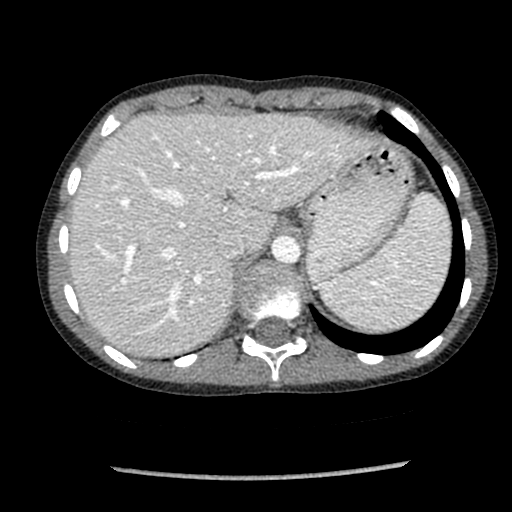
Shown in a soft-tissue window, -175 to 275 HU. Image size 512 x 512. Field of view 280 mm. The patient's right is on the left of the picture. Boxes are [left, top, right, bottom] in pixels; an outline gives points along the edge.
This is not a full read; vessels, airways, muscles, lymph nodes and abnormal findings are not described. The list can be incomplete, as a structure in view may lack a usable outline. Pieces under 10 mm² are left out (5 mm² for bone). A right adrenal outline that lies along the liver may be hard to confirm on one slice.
Transverse CT slice, boy, 12 years old, with intravenous and oral contrast.
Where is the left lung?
Outline 381,113 387,114 408,130 441,170 455,202 463,242 463,279 459,298 449,320 426,343 395,353 357,351 340,345 321,329 314,316 316,312 339,328 356,334 395,334 415,324 432,309 450,274 454,223 448,203 425,161 407,145 386,133 380,119.
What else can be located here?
- Spinal canal: [255, 319, 289, 346]
- Liver: outline 178,114 299,115 377,143 341,165 306,197 277,211 275,225 264,244 233,262 229,311 211,335 169,357 138,357 106,340 84,311 71,270 72,210 89,164 120,127 142,116
- Spleen: outline 420,192 429,192 440,201 450,225 449,262 439,293 420,316 397,329 362,329 346,322 324,303 319,287 376,253 402,225 413,198
- Stomach: outline 378,147 398,150 411,163 414,181 407,208 395,228 375,249 313,284 306,269 307,230 300,221 299,213 307,200 347,164
- Skeleton: [58, 225, 68, 253]; [64, 284, 78, 313]; [67, 168, 81, 194]; [101, 115, 119, 136]; [104, 345, 135, 368]; [174, 354, 196, 367]; outline 245,336 248,336 256,343 269,348 277,348 289,342 295,344 297,342 297,339 301,338 305,341 306,347 302,352 298,354 292,354 282,360 277,369 277,379 274,380 272,378 272,369 263,358 259,356 252,356 244,351 242,344; [253, 286, 299, 319]; [358, 353, 383, 364]; [392, 108, 418, 132]; [415, 336, 442, 357]; [443, 165, 459, 196]; [460, 278, 471, 307]; [462, 219, 471, 249]
- Outer skin contour: outline 190,74 220,74 252,80 319,75 370,82 405,98 439,131 460,155 481,190 493,222 497,246 497,271 491,296 477,325 455,353 421,376 357,391 193,396 130,385 98,370 74,352 46,313 36,271 38,225 56,172 80,132 110,99 140,84